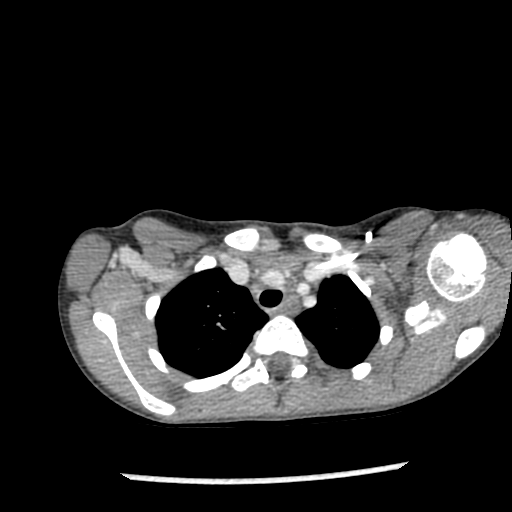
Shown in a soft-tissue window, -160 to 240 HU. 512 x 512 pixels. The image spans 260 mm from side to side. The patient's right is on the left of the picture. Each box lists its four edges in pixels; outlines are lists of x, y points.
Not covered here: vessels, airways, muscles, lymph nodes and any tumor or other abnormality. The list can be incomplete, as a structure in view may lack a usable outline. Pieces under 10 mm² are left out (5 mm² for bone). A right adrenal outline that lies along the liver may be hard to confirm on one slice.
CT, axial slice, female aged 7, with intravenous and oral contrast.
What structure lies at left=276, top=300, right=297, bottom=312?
Esophagus.
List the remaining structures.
- Right lung: outline (215, 267) (222, 268) (236, 284) (246, 287) (254, 295) (266, 289) (276, 289) (282, 296) (279, 303) (267, 311) (267, 321) (255, 332) (234, 365) (220, 373) (198, 378) (173, 368) (165, 361) (158, 348) (154, 319) (162, 298) (177, 283) (192, 273)
- Spinal canal: left=270, top=353, right=290, bottom=374
- Left lung: outline (335, 276) (344, 276) (351, 281) (367, 301) (377, 323) (377, 338) (374, 343) (359, 362) (349, 367) (340, 367) (326, 361) (296, 321) (302, 313) (316, 306) (322, 283)
- Bones: outline (96, 312) (105, 313) (113, 319) (116, 326) (118, 347) (128, 369) (143, 389) (174, 408) (174, 410) (170, 414) (157, 413) (148, 409) (142, 403) (136, 389) (118, 361) (109, 338) (101, 330) (98, 329) (93, 322) (93, 315); left=145, top=295, right=159, bottom=319; left=148, top=348, right=167, bottom=372; outline (245, 353) (249, 356) (250, 361) (248, 365) (239, 373) (242, 374) (252, 368) (256, 361) (259, 359) (264, 365) (268, 374) (267, 383) (258, 382) (250, 385) (244, 390) (238, 391) (232, 386) (232, 382) (235, 377) (233, 376) (226, 383) (201, 392) (190, 391) (184, 386) (187, 382) (215, 376) (229, 370) (241, 360); left=195, top=256, right=215, bottom=271; left=225, top=228, right=258, bottom=250; left=254, top=316, right=307, bottom=355; left=291, top=364, right=306, bottom=377; left=305, top=234, right=340, bottom=253; left=348, top=269, right=370, bottom=296; left=352, top=362, right=370, bottom=379; left=380, top=325, right=392, bottom=344; outline (423, 301) (426, 302) (428, 305) (428, 310) (431, 313) (436, 310) (439, 310) (445, 318) (437, 325) (431, 327) (428, 330) (421, 333) (416, 333) (415, 327) (413, 325) (410, 325) (406, 321) (405, 314) (409, 308) (416, 306); outline (461, 233) (471, 236) (481, 248) (486, 262) (485, 269) (482, 272) (485, 279) (482, 286) (473, 295) (453, 301) (440, 294) (435, 288) (428, 275) (427, 267) (430, 254) (436, 245) (440, 242) (447, 242); left=455, top=327, right=484, bottom=357
- Skin surface: outline (398, 207) (485, 209) (510, 220) (510, 302) (499, 331) (477, 360) (445, 387) (423, 399) (366, 414) (169, 426) (135, 415) (105, 396) (84, 375) (68, 348) (58, 312) (58, 284) (70, 247) (87, 230) (117, 224) (150, 210) (167, 210) (210, 220) (345, 224)